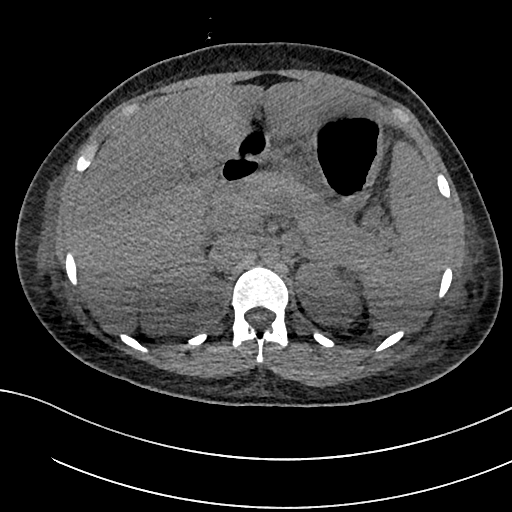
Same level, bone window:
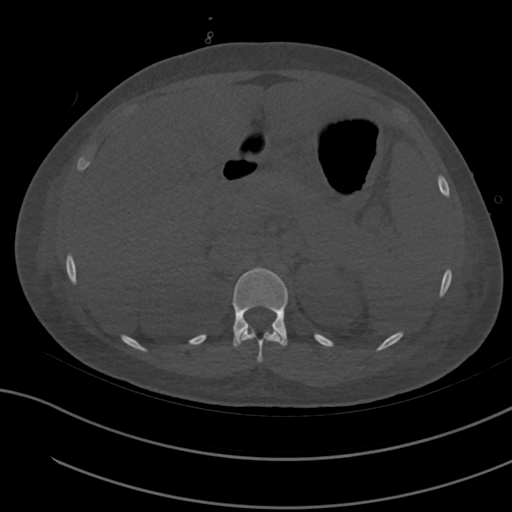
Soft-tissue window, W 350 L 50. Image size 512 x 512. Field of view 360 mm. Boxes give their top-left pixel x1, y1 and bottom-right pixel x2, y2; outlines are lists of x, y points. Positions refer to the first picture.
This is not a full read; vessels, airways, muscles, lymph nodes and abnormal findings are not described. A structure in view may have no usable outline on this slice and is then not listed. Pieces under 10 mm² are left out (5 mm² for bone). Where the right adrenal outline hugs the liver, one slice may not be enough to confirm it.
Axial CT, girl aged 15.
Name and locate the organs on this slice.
Vertebral canal: outline [257, 307, 263, 307, 270, 310, 273, 312, 275, 316, 269, 325, 262, 329, 253, 327, 244, 317, 244, 314, 247, 311]
Liver: outline [285, 82, 311, 82, 351, 90, 377, 99, 382, 109, 375, 114, 329, 117, 318, 122, 303, 137, 279, 142, 273, 137, 264, 109, 259, 105, 251, 113, 249, 129, 235, 141, 233, 155, 225, 160, 219, 160, 204, 140, 192, 139, 186, 150, 189, 171, 201, 179, 217, 168, 219, 170, 211, 206, 209, 241, 203, 247, 172, 255, 156, 266, 139, 289, 136, 325, 126, 333, 107, 333, 82, 298, 72, 247, 76, 198, 95, 155, 131, 117, 164, 96, 236, 85, 251, 85, 264, 90, 271, 84]
Gallbladder: outline [196, 140, 202, 141, 207, 145, 215, 161, 215, 166, 210, 173, 202, 177, 198, 177, 193, 173, 189, 163, 189, 147, 190, 144]
Spleen: outline [400, 141, 407, 141, 416, 149, 440, 192, 450, 231, 450, 255, 441, 275, 437, 296, 423, 323, 415, 329, 379, 333, 370, 320, 362, 279, 386, 263, 395, 249, 391, 162, 394, 147]
Stomach: outline [352, 116, 373, 118, 384, 131, 377, 180, 364, 203, 354, 211, 337, 208, 316, 188, 294, 174, 265, 170, 260, 160, 235, 155, 239, 140, 256, 128, 265, 128, 275, 143, 288, 144, 307, 136, 321, 122]
Pancreas: outline [268, 171, 300, 180, 363, 230, 391, 233, 394, 237, 391, 255, 363, 274, 320, 257, 305, 241, 291, 205, 281, 199, 265, 213, 258, 227, 232, 227, 228, 223, 228, 206, 234, 192, 242, 182]
Duodenum: outline [232, 158, 259, 162, 261, 170, 243, 179, 235, 187, 227, 203, 227, 229, 222, 232, 214, 232, 211, 229, 213, 202, 221, 178, 221, 166, 225, 161]
Right kidney: outline [189, 252, 201, 253, 211, 274, 225, 282, 222, 315, 213, 327, 192, 335, 151, 337, 143, 330, 140, 317, 144, 285, 164, 263]
Left kidney: outline [316, 261, 331, 262, 341, 266, 356, 279, 360, 291, 361, 310, 357, 322, 352, 327, 341, 330, 322, 327, 308, 316, 302, 306, 295, 290, 296, 273, 304, 264]
Bone: outline [69, 254, 71, 255, 75, 264, 75, 283, 73, 283, 69, 278, 66, 270, 66, 258]; outline [90, 145, 94, 146, 95, 150, 89, 164, 85, 168, 80, 170, 77, 167, 78, 160, 82, 156, 85, 149]; x1=121 y1=335 x2=146 y2=351; x1=124 y1=105 x2=136 y2=114; x1=189 y1=334 x2=205 y2=344; outline [258, 267, 273, 272, 287, 290, 287, 302, 283, 317, 287, 342, 285, 345, 267, 340, 264, 337, 266, 332, 271, 333, 273, 331, 271, 325, 276, 318, 276, 314, 262, 304, 250, 307, 243, 314, 243, 318, 253, 329, 255, 336, 243, 340, 236, 346, 233, 344, 235, 310, 232, 302, 234, 288, 244, 273]; x1=257 y1=339 x2=263 y2=361; x1=314 y1=333 x2=333 y2=346; outline [397, 332, 402, 332, 402, 335, 397, 341, 383, 349, 377, 350, 377, 348, 388, 337]; x1=396 y1=110 x2=408 y2=121; x1=437 y1=175 x2=449 y2=196; outline [447, 269, 451, 271, 451, 280, 446, 291, 440, 296, 439, 294, 442, 277]
Body surface (skin): outline [230, 42, 311, 44, 372, 62, 406, 84, 425, 103, 457, 147, 487, 209, 501, 256, 503, 282, 495, 320, 481, 344, 438, 379, 384, 399, 340, 407, 230, 407, 200, 403, 149, 391, 93, 369, 69, 353, 37, 317, 20, 282, 14, 243, 24, 197, 44, 159, 77, 120, 137, 72, 167, 58]